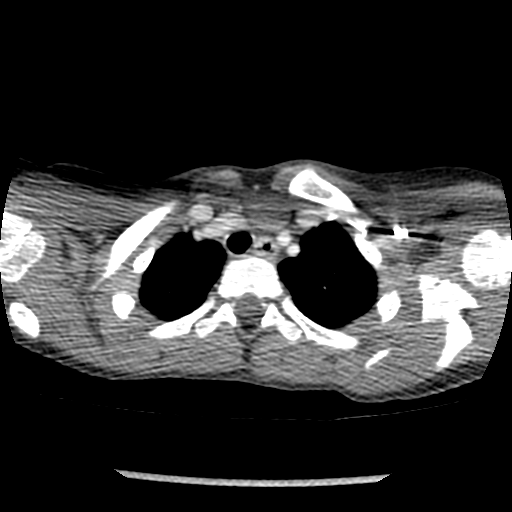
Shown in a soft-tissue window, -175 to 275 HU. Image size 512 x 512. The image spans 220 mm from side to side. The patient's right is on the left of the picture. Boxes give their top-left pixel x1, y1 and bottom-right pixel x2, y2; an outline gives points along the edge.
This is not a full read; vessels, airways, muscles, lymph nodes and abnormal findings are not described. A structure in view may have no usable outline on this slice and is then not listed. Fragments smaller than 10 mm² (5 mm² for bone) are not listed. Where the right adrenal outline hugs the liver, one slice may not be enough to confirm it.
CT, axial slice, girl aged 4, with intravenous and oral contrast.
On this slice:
| Label | Position |
|---|---|
| Spinal canal | x1=235 y1=297 x2=262 y2=323 |
| Right lung | outline [181, 233, 189, 234, 196, 242, 217, 242, 225, 252, 225, 259, 218, 277, 197, 307, 173, 319, 163, 319, 143, 305, 140, 298, 142, 279, 157, 251] |
| Left lung | outline [327, 222, 334, 222, 347, 234, 372, 269, 376, 289, 374, 300, 366, 311, 335, 327, 323, 325, 306, 315, 296, 305, 278, 271, 282, 261, 295, 258, 301, 252, 302, 237] |
| Esophagus | x1=252 y1=237 x2=280 y2=259 |
| Bones | x1=0 y1=211 x2=45 y2=281; x1=9 y1=302 x2=39 y2=336; outline [162, 207, 166, 207, 169, 210, 163, 215, 162, 219, 159, 221, 159, 224, 156, 225, 143, 238, 141, 243, 120, 264, 120, 267, 114, 271, 115, 273, 111, 273, 105, 276, 104, 274, 107, 272, 106, 267, 108, 265, 107, 261, 111, 257, 112, 246, 115, 241, 135, 222, 150, 212]; x1=112 y1=293 x2=134 y2=319; x1=131 y1=247 x2=154 y2=272; outline [211, 299, 214, 302, 213, 306, 210, 307, 196, 321, 198, 322, 200, 320, 212, 318, 221, 305, 228, 304, 233, 310, 233, 314, 236, 318, 235, 324, 224, 320, 218, 321, 213, 330, 202, 337, 200, 337, 196, 332, 195, 322, 191, 325, 188, 332, 182, 334, 184, 336, 183, 337, 174, 335, 167, 338, 160, 338, 151, 334, 158, 326, 164, 323, 173, 322, 191, 314]; x1=218 y1=257 x2=282 y2=297; outline [286, 297, 288, 297, 289, 301, 305, 317, 328, 330, 338, 331, 352, 337, 355, 340, 355, 344, 352, 347, 345, 349, 319, 344, 312, 339, 308, 339, 303, 331, 300, 333, 300, 336, 294, 340, 294, 343, 290, 343, 291, 341, 283, 335, 277, 324, 263, 326, 261, 323, 262, 318, 268, 306, 272, 304, 287, 321, 294, 324, 293, 326, 295, 328, 301, 328, 284, 310, 282, 302]; outline [305, 169, 312, 170, 319, 177, 339, 189, 349, 199, 354, 210, 350, 211, 338, 207, 331, 207, 292, 193, 289, 190, 290, 182, 299, 172]; x1=354 y1=235 x2=381 y2=265; x1=366 y1=350 x2=387 y2=368; x1=377 y1=291 x2=400 y2=322; outline [421, 275, 432, 275, 440, 280, 447, 279, 451, 283, 458, 284, 474, 298, 478, 306, 462, 307, 458, 310, 457, 312, 470, 329, 472, 339, 452, 358, 447, 366, 441, 368, 436, 363, 442, 355, 441, 352, 446, 344, 446, 327, 449, 323, 442, 316, 439, 318, 422, 317, 423, 305, 421, 302, 423, 298, 418, 288]; x1=460 y1=230 x2=511 y2=288 |
| Skin surface | outline [297, 159, 318, 160, 367, 171, 459, 166, 484, 172, 497, 182, 510, 206, 507, 210, 511, 233, 510, 306, 489, 359, 474, 379, 419, 399, 362, 403, 329, 392, 283, 390, 233, 381, 107, 379, 39, 355, 16, 338, 1, 305, 0, 229, 1, 205, 21, 167, 68, 163, 127, 180, 149, 181, 203, 166, 264, 166] |